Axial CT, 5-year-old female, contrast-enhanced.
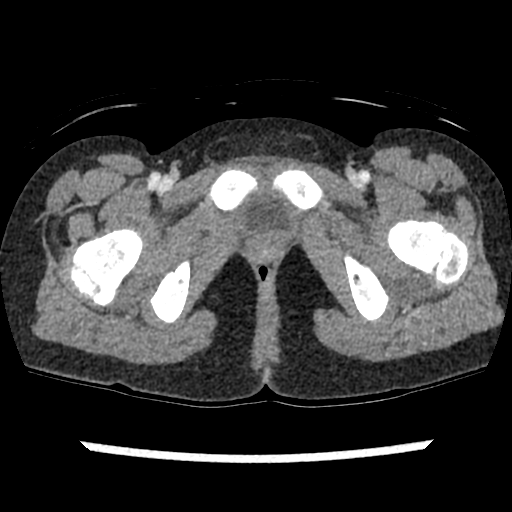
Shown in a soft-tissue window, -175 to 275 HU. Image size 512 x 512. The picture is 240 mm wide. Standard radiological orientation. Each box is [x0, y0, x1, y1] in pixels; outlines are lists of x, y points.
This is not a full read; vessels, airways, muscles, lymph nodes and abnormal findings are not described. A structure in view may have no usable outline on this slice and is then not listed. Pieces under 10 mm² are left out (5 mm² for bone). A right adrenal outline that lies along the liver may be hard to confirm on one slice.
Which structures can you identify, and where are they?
- Bladder: [239, 187, 298, 237]
- Upper right femur: outline 118,229 129,229 139,235 142,241 141,253 134,266 119,282 112,301 107,305 101,305 84,294 73,282 71,260 74,251 82,244
- Upper left femur: outline 403,220 440,224 465,244 467,248 465,269 455,282 440,287 425,270 403,261 392,252 388,245 388,232 394,224
- Remaining bones: [150, 261, 190, 322]; [209, 170, 256, 210]; [274, 170, 322, 209]; outline 346,256 351,257 362,266 367,267 377,278 388,297 384,311 374,320 369,320 364,317 356,307 351,294 345,267 344,259
- Body surface (skin): outline 244,117 302,120 357,141 395,128 427,128 456,138 485,162 510,210 510,302 489,357 477,371 426,389 345,399 310,401 261,393 232,401 198,402 121,387 94,387 63,381 42,375 26,363 1,302 1,229 24,187 42,163 64,146 84,138 119,135 152,148 164,148 217,122